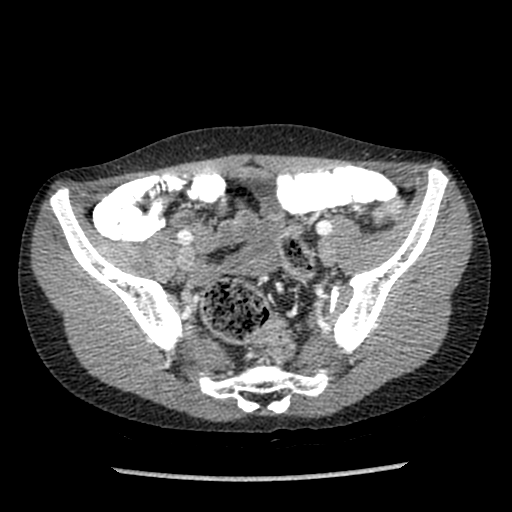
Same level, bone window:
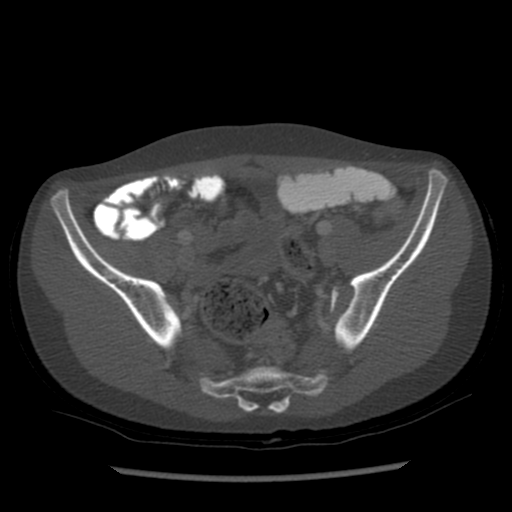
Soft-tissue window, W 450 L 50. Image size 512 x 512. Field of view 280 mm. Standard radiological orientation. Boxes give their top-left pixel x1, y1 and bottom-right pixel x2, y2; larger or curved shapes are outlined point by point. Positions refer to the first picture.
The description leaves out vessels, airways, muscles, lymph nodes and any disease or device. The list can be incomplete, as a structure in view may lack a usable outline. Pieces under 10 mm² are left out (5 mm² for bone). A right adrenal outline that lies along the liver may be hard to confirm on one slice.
Pediatric CT, axial slice, 12 y, boy, with intravenous and oral contrast.
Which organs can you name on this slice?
Small intestine and large intestine.
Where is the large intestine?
Outline [223, 277, 249, 281, 265, 297, 270, 309, 283, 317, 295, 342, 292, 359, 276, 364, 262, 344, 229, 343, 211, 333, 200, 315, 199, 297, 208, 283]; outline [292, 224, 299, 224, 301, 235, 316, 261, 315, 274, 306, 280, 296, 280, 287, 273, 276, 248, 277, 236, 285, 228]; outline [397, 196, 400, 196, 406, 205, 404, 211, 396, 219, 382, 225, 377, 225, 373, 220, 371, 214, 372, 210, 380, 204].
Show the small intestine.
Outline [341, 165, 359, 166, 381, 174, 397, 188, 396, 194, 383, 201, 372, 201, 359, 212, 331, 207, 289, 215, 273, 239, 278, 262, 263, 274, 226, 273, 196, 285, 190, 279, 195, 260, 194, 236, 187, 229, 166, 226, 143, 240, 127, 241, 102, 234, 93, 221, 94, 209, 104, 197, 117, 187, 145, 176, 191, 176, 242, 167, 275, 172, 312, 172].
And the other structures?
Bones: outline [65, 188, 79, 226, 98, 253, 122, 271, 151, 279, 161, 286, 181, 322, 181, 336, 177, 337, 172, 348, 166, 350, 149, 342, 147, 334, 124, 302, 120, 301, 121, 298, 78, 263, 50, 203, 52, 196]; outline [259, 366, 274, 366, 283, 372, 312, 378, 320, 370, 324, 370, 328, 378, 327, 384, 317, 395, 298, 393, 290, 387, 281, 387, 263, 392, 239, 389, 237, 393, 243, 399, 258, 405, 257, 408, 249, 412, 239, 407, 237, 399, 233, 396, 216, 398, 201, 390, 200, 378, 207, 377, 214, 382, 219, 382, 238, 377, 248, 370]; x1=268 y1=395 x2=290 y2=413; outline [432, 168, 440, 171, 447, 178, 447, 183, 430, 237, 415, 261, 391, 286, 378, 320, 369, 333, 355, 348, 347, 352, 336, 342, 333, 329, 335, 320, 348, 307, 353, 295, 349, 282, 357, 273, 381, 265, 404, 242, 420, 210, 427, 190, 428, 171]
Skin surface: outline [276, 123, 310, 126, 383, 146, 428, 152, 444, 158, 456, 168, 481, 214, 491, 260, 487, 314, 479, 339, 466, 362, 438, 389, 400, 409, 339, 427, 270, 434, 161, 428, 112, 415, 71, 394, 40, 359, 20, 304, 20, 241, 28, 210, 39, 189, 60, 172, 112, 160, 181, 132]